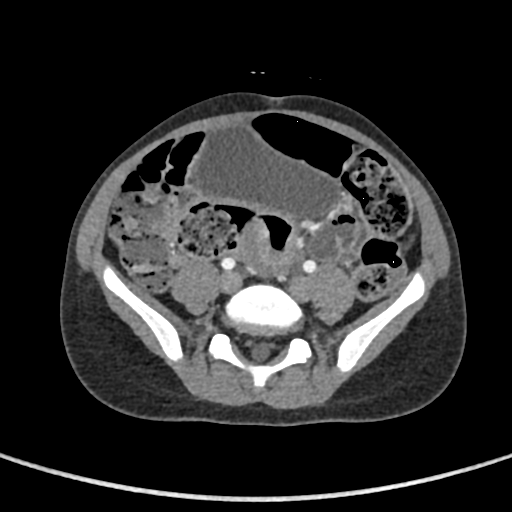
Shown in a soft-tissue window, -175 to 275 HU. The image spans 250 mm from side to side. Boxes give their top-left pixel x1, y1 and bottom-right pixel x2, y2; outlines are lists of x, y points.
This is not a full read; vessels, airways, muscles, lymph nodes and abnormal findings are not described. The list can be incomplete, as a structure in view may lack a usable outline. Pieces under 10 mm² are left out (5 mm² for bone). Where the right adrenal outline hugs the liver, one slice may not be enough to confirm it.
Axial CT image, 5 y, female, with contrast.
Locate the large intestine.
Outline [141, 162, 161, 172, 177, 202, 179, 220, 190, 205, 200, 200, 249, 206, 256, 211, 243, 232, 238, 251, 201, 259, 182, 250, 183, 259, 174, 270, 170, 285, 161, 293, 147, 291, 127, 273, 120, 263, 117, 245, 108, 236, 109, 215, 118, 188, 125, 175]; outline [272, 111, 306, 118, 375, 149, 390, 162, 407, 188, 411, 216, 395, 239, 407, 271, 402, 280, 379, 299, 363, 301, 352, 287, 352, 274, 360, 267, 360, 248, 370, 235, 358, 204, 335, 178, 277, 151, 256, 133, 251, 120]; about 51.5 cm² on this slice.
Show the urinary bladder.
Outline [227, 124, 247, 126, 275, 152, 332, 179, 338, 191, 334, 206, 316, 217, 298, 217, 258, 205, 200, 195, 192, 182, 196, 160, 209, 133]; about 20.4 cm² on this slice.
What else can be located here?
Small intestine: outline [197, 129, 203, 130, 206, 133, 193, 163, 190, 176, 191, 186, 198, 197, 182, 211, 172, 186, 166, 180, 162, 170, 153, 163, 142, 161, 140, 158, 163, 140]; x1=307 y1=210 x2=368 y2=263; about 11.5 cm² on this slice
Rectum: outline [261, 212, 283, 216, 291, 220, 297, 227, 294, 262, 288, 271, 279, 275, 264, 276, 250, 267, 242, 257, 241, 245, 246, 230, 255, 216]; about 7.0 cm² on this slice
Skeleton: outline [107, 267, 112, 270, 120, 281, 136, 297, 170, 323, 177, 333, 182, 354, 181, 357, 176, 360, 168, 357, 156, 335, 145, 320, 105, 284, 103, 276]; outline [216, 334, 223, 334, 228, 337, 232, 352, 243, 364, 244, 367, 240, 367, 227, 360, 214, 357, 210, 352, 209, 348, 212, 338]; x1=226 y1=285 x2=301 y2=327; outline [296, 338, 305, 341, 309, 347, 311, 353, 306, 358, 306, 360, 304, 362, 292, 363, 271, 373, 266, 378, 262, 386, 255, 385, 254, 376, 248, 368, 250, 366, 273, 366, 278, 364, 287, 355, 291, 341]; outline [417, 273, 420, 275, 424, 284, 422, 295, 396, 314, 371, 340, 354, 365, 350, 369, 342, 371, 337, 365, 338, 353, 347, 335, 387, 309, 402, 294]
Outer skin contour: outline [233, 92, 272, 97, 311, 95, 343, 104, 377, 126, 411, 159, 435, 190, 457, 241, 465, 298, 466, 335, 461, 359, 452, 379, 425, 406, 399, 417, 364, 423, 265, 426, 155, 421, 125, 415, 108, 407, 79, 380, 64, 346, 59, 306, 68, 241, 82, 202, 106, 168, 153, 128, 192, 104]